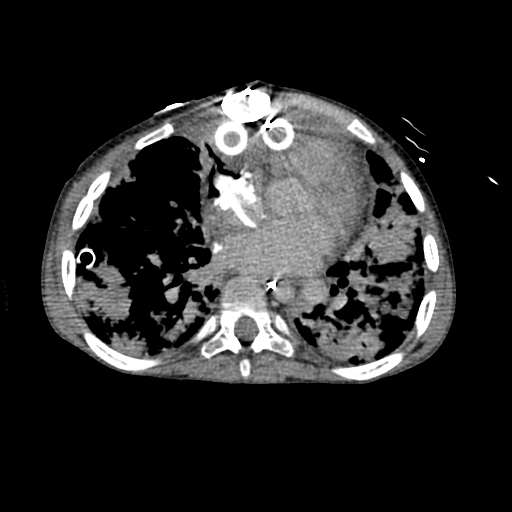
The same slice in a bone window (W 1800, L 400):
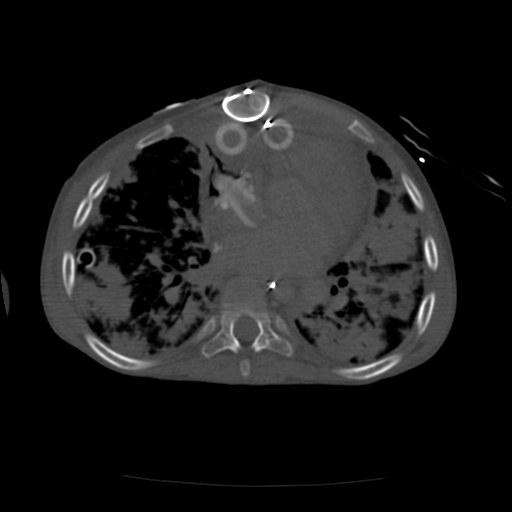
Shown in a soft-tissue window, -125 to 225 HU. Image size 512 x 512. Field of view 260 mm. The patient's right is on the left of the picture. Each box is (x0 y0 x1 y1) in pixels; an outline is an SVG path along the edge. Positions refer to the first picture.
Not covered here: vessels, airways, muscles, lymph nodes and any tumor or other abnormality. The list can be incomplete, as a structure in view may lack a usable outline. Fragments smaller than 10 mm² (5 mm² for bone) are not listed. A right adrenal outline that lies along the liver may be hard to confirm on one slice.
Axial CT, male, 6 years old, IV contrast given.
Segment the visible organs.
| Structure | Location |
|---|---|
| Spinal canal | (233 316 257 340) |
| Right lung | outline M172 137L184 138L197 153L199 167L194 172L199 178V211L197 217L187 211L186 218L191 227L201 233L202 241L193 245L208 250L209 258L200 265L191 255L178 284L174 283L175 273L172 271L161 279L165 288L163 296L169 304L179 299L184 283L189 284L201 298L194 299L190 295L182 309L170 316L169 326L162 321L168 316L164 310L150 312V317L161 326L160 337L168 343L150 353L146 336L131 317L133 299L127 279L116 265L109 262L105 252L98 257L91 247H78L77 244L88 226L101 220L100 203L106 191L135 179L130 163L137 155L147 146Z with a hole M153 252L162 260L159 268L146 257Z; (88 316 108 339); outline M198 319L201 322L195 331L187 338L180 341L179 340L190 326Z; (204 288 216 299) |
| Left lung | outline M417 244L423 250L424 292L413 327L392 352L382 357L377 355L379 333L369 325L361 327L353 323L347 329H338L329 323H320L312 343L299 334L294 321L304 312L319 303L339 307L344 302L341 295L330 294L326 271L335 260L341 257L358 259L369 253L380 263H385L403 258Z |
| Heart | outline M278 115L317 124L346 146L351 166L365 185L361 223L339 255L315 277L216 271L211 266L206 236L208 213L216 198L214 177L216 174L239 177L241 172L216 150L211 141L212 131L225 121L252 123Z |
| Esophagus | (262 276 280 292) |
| Bones | (61 251 75 295); outline M108 172L109 176L107 183L101 193L92 201V208L87 218L79 227L74 228L73 219L79 203L87 195L92 183L99 176Z; outline M87 333L92 335L106 346L118 353L131 358L153 361L155 363L148 367L136 370L117 367L100 357L90 347L85 337Z; (136 124 172 148); (198 317 215 337); outline M236 306L242 308L247 306L255 312H265L270 321L269 327L292 346V355H281L269 348H264L259 351L250 349L248 351L246 349L252 344L259 333V328L253 317L242 312L234 322L233 334L240 346L244 349L238 353L227 348L216 352L208 359L204 358L201 355L202 345L211 340L221 330L222 324L220 320L223 312L225 310L233 312Z; (238 358 252 377); (276 316 286 331); outline M394 354H400V360L393 367L383 373L370 378H348L335 371L341 368L342 369L365 365Z; (348 120 373 142); (401 173 423 210); outline M430 292H434L435 294L434 308L427 327L419 335L416 324L418 311L423 299Z; (424 235 438 270) |
| Skin surface | outline M249 82L296 88L341 102L379 125L415 160L443 220L455 275V307L451 324L439 347L421 363L366 383L242 384L165 379L112 369L66 341L52 327L42 301V256L58 196L79 165L103 143L167 106Z |